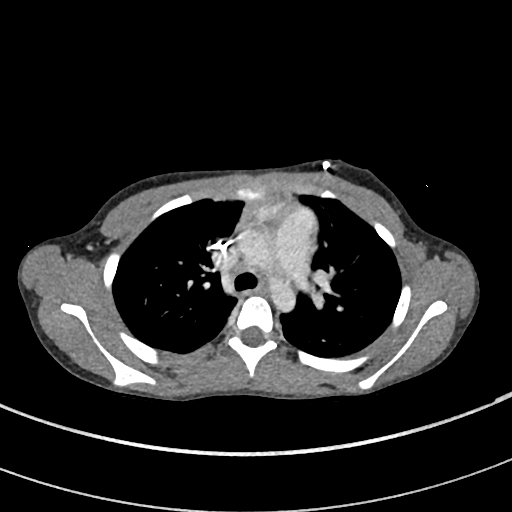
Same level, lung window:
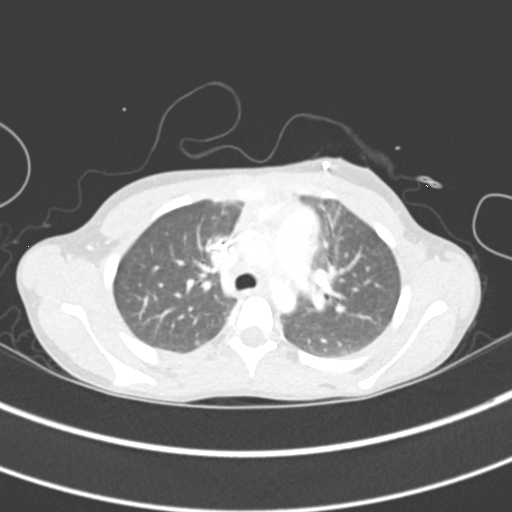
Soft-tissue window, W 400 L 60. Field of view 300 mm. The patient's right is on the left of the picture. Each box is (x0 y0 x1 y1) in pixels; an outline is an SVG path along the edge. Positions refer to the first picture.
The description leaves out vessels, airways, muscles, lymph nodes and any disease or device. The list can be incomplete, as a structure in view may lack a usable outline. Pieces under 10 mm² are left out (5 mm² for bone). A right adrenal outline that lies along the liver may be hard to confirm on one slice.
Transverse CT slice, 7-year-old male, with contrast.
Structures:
- Right lung: outline M200 200L242 204L232 231L207 241L205 251L210 264H199L200 276L218 274L223 293L235 301L214 337L181 353L154 347L139 339L120 314L112 288L120 260L134 241L163 214Z with a hole M207 279L212 284L204 290L201 284Z
- Thymus: outline M261 201H270L272 203L255 208L243 224L238 227L239 221L246 205L253 202Z
- Spinal canal: outline M251 327L258 328L263 335L261 343L254 346L247 345L242 339L243 332Z
- Esophagus: (256 283 269 295)
- Left lung: outline M306 197L336 200L369 225L388 246L399 270L401 287L391 320L371 342L341 355H315L284 336L281 317L295 309L300 296L307 298L317 310L324 308L328 297L339 296L332 288L338 273L336 268L331 264L326 269L315 265V257L328 243L321 238L318 215L303 201Z
- Skeleton: outline M63 303L78 305L83 309L86 314L89 328L93 336L110 355L123 364L150 377L155 382L153 384L147 382H132L125 385L116 384L114 382L116 374L109 360L94 341L93 337L87 330L83 322L77 316L66 313L61 309V305Z; outline M114 254L118 256L117 266L111 282L107 286L104 282L103 272L108 258Z; outline M121 333H124L151 348L155 352L156 362H147L138 357L125 344L120 335Z; outline M186 195L189 196L191 199L189 203H185L164 211L155 217L153 216L163 205Z; outline M233 337H237L244 345L251 348L262 346L269 340L273 341L276 344V346L273 349L266 352L257 361L253 375L251 376L246 363L228 343V341Z; outline M254 296L264 299L269 306L272 327L268 332H265L257 325H251L243 329H240L237 326L238 316L240 314L244 302Z; (238 190 259 198); outline M299 352H303L317 358L332 360L345 361L363 357L365 359L360 364L350 370L344 372H332L321 370L303 363L299 357Z; (322 191 334 196); outline M436 301L444 302L447 306L446 309L440 314L432 316L428 319L420 328L404 352L389 365L369 387L362 388L359 385V383L372 376L397 354L418 326L426 310Z; (375 223 394 245); outline M405 287H408L410 290L408 308L402 321L398 325H395L394 314L402 290Z
- Outer skin contour: outline M319 159L340 160L373 174L395 195L420 227L457 247L471 262L479 286L477 307L454 348L432 369L366 397L284 400L225 396L160 402L116 395L90 385L67 371L39 340L18 285V270L23 258L38 244L83 226L123 188L165 173L271 168Z